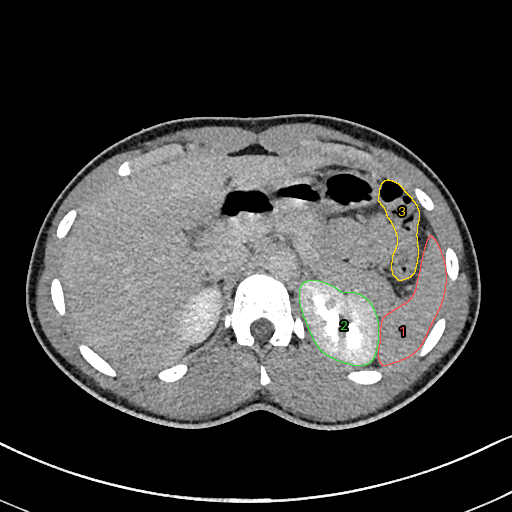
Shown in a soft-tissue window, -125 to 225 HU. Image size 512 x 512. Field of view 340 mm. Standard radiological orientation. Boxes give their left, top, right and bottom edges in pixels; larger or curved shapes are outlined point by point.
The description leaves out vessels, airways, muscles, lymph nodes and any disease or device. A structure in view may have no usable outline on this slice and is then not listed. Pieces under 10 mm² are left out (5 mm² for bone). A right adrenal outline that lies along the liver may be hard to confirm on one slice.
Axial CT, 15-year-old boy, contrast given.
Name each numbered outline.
1: spleen
2: left kidney
3: large intestine
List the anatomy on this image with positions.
| Organ or tissue | Where |
|---|---|
| Liver | outline (208, 156) (305, 158) (322, 160) (327, 164) (236, 185) (222, 192) (206, 220) (184, 233) (186, 244) (199, 255) (205, 267) (203, 282) (187, 296) (177, 319) (176, 337) (185, 349) (184, 353) (156, 373) (127, 373) (97, 354) (72, 321) (61, 278) (66, 238) (84, 205) (109, 186) (162, 164) |
| Right kidney | outline (206, 287) (214, 288) (221, 294) (222, 305) (219, 319) (213, 331) (206, 338) (195, 345) (188, 345) (180, 339) (178, 334) (180, 318) (188, 300) |
| Gallbladder | left=187, top=230, right=199, bottom=241 |
| Duodenum | outline (249, 184) (263, 184) (269, 189) (275, 205) (280, 212) (279, 216) (266, 220) (248, 221) (216, 232) (210, 224) (210, 218) (217, 209) (223, 194) (230, 189) |
| Right adrenal gland | left=213, top=282, right=218, bottom=288 |
| Pancreas | outline (288, 215) (314, 216) (329, 251) (335, 257) (351, 268) (383, 276) (393, 291) (390, 308) (380, 315) (372, 301) (363, 293) (356, 290) (344, 291) (324, 280) (307, 265) (290, 239) (282, 233) (266, 233) (245, 243) (222, 235) (225, 231) (244, 224) (273, 221) |
| Spinal canal | outline (258, 320) (265, 320) (271, 323) (273, 326) (272, 334) (263, 341) (259, 340) (252, 333) (252, 326) |
| Stomach | outline (329, 170) (357, 171) (371, 177) (376, 187) (375, 203) (369, 207) (353, 207) (319, 214) (289, 213) (279, 208) (271, 190) (272, 186) (301, 177) (315, 177) (322, 180) |
| Left kidney | outline (307, 280) (325, 282) (342, 292) (358, 293) (371, 303) (378, 321) (378, 342) (375, 355) (369, 363) (352, 365) (338, 361) (326, 355) (316, 345) (299, 302) (300, 286) |
| Small intestine | outline (379, 213) (385, 216) (395, 234) (395, 244) (389, 262) (380, 268) (357, 267) (341, 259) (328, 246) (319, 224) (322, 217) (331, 219) (349, 217) (366, 225) |
| Spleen | outline (430, 235) (437, 242) (445, 264) (446, 283) (441, 305) (420, 347) (404, 359) (382, 365) (378, 358) (382, 318) (412, 296) (424, 247) |
| Large intestine | outline (387, 179) (398, 183) (412, 198) (419, 210) (416, 234) (418, 246) (417, 263) (414, 273) (402, 280) (398, 280) (391, 270) (392, 255) (397, 244) (397, 236) (384, 208) (378, 201) (380, 185) |
| Bones | outline (55, 279) (60, 283) (62, 288) (64, 298) (64, 312) (62, 314) (56, 309) (51, 297) (51, 284); outline (72, 210) (75, 211) (74, 220) (66, 234) (63, 237) (59, 237) (57, 235) (57, 228) (65, 215); outline (82, 345) (88, 347) (106, 362) (115, 372) (115, 375) (111, 376) (105, 374) (89, 363) (80, 351) (80, 346); left=118, top=162, right=130, bottom=175; outline (179, 364) (183, 364) (186, 367) (185, 373) (180, 378) (172, 382) (167, 382) (160, 378) (159, 374) (162, 371); outline (254, 274) (269, 276) (283, 285) (288, 294) (292, 319) (295, 321) (299, 318) (302, 323) (303, 337) (299, 337) (293, 330) (287, 345) (275, 346) (270, 341) (275, 326) (265, 316) (261, 316) (249, 326) (250, 334) (254, 339) (253, 343) (251, 345) (238, 343) (232, 325) (226, 326) (225, 318) (233, 311) (238, 286); left=260, top=367, right=269, bottom=384; outline (353, 371) (377, 371) (380, 373) (381, 377) (372, 384) (360, 384) (351, 380) (348, 377); left=415, top=189, right=433, bottom=210; outline (441, 319) (445, 322) (442, 334) (435, 345) (427, 353) (421, 355) (421, 349) (427, 337) (435, 324); outline (449, 248) (454, 252) (458, 261) (458, 272) (455, 279) (452, 279) (448, 275) (446, 269) (445, 256) (446, 251) |
| Skin surface | outline (282, 114) (332, 116) (377, 130) (405, 146) (440, 179) (465, 221) (479, 269) (479, 310) (461, 352) (442, 375) (413, 400) (375, 421) (346, 429) (305, 427) (266, 411) (253, 411) (210, 427) (171, 427) (125, 413) (85, 391) (45, 352) (32, 329) (26, 306) (26, 280) (32, 251) (42, 223) (57, 197) (98, 154) (150, 126) (194, 116) |